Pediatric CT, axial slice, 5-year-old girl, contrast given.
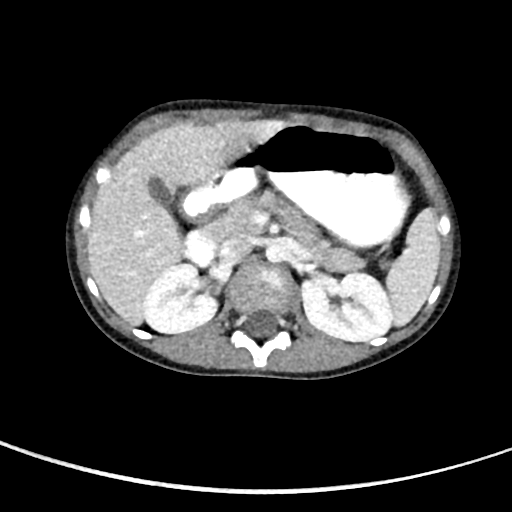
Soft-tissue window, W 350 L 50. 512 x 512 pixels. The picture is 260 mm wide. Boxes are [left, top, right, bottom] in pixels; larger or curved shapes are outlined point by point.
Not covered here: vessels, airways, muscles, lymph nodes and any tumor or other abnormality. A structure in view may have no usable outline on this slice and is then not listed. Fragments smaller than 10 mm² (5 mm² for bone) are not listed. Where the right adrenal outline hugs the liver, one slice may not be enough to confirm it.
Anatomy:
[{"structure": "liver", "location": ["outline 240,120 287,123 248,143 242,151 192,183 173,185 156,172 145,178 147,195 168,212 181,234 182,258 163,270 148,286 142,301 142,322 132,325 108,304 90,269 88,237 96,195 122,156 156,132 175,125 204,126"], "area": "area 39.9 cm²"},
{"structure": "right kidney", "location": ["outline 182,264 195,267 198,275 192,284 177,289 172,296 180,298 208,295 217,301 217,308 212,317 201,325 181,332 163,333 153,329 146,321 143,310 144,299 149,288 160,275 173,266"], "area": "area 8.7 cm²"},
{"structure": "gallbladder", "location": ["outline 155,174 165,179 172,189 172,199 167,203 158,203 149,195 147,191 146,181 151,175"], "area": "area 1.6 cm²"},
{"structure": "stomach", "location": ["outline 297,122 323,129 368,134 389,147 411,196 407,216 392,237 368,249 351,248 304,214 263,177 253,191 222,205 201,221 191,222 181,216 178,201 187,188 257,141"], "area": "area 42.7 cm²"},
{"structure": "duodenum", "location": ["outline 199,227 203,227 208,231 216,245 215,255 210,264 206,267 200,267 189,260 184,254 183,249 184,239 186,235 190,231"], "area": "area 2.6 cm²"},
{"structure": "pancreas", "location": ["outline 266,190 275,193 301,213 319,230 332,248 349,250 366,263 358,269 347,272 326,270 314,254 282,225 274,213 262,208 255,209 251,214 251,221 263,229 260,234 239,232 222,242 218,242 213,237 207,227 209,222 223,215 238,200 257,198"], "area": "area 10.5 cm²"},
{"structure": "vertebral canal", "location": ["outline 258,310 266,310 272,313 276,319 276,329 271,335 267,337 255,337 251,335 246,329 246,320 248,316"]},
{"structure": "left kidney", "location": ["outline 350,273 371,276 387,295 392,321 389,329 379,337 366,341 339,339 317,328 306,315 302,298 302,283 305,280 311,280 320,286 327,296 329,308 336,310 343,302 353,301 340,287 342,279"], "area": "area 11.2 cm²"},
{"structure": "spleen", "location": ["outline 430,207 436,214 439,236 437,270 419,309 409,321 395,327 392,303 386,287 387,273 380,263 384,260 394,260 401,255 412,223 422,211"], "area": "area 10.5 cm²"},
{"structure": "bone", "location": ["[80, 208, 89, 225]", "[88, 280, 97, 293]", "[97, 169, 109, 182]", "[135, 330, 149, 338]", "outline 236,332 244,334 259,347 263,346 282,332 287,334 289,338 289,343 286,347 282,349 273,349 268,354 263,365 256,365 249,350 245,347 238,347 233,342 232,337", "[266, 274, 278, 283]", "[372, 338, 384, 345]", "[429, 288, 439, 302]", "[439, 218, 449, 233]"]},
{"structure": "body surface (skin)", "location": ["outline 195,98 319,104 359,110 400,124 420,141 451,192 461,227 461,257 453,293 441,316 421,338 384,361 348,374 322,379 283,379 175,371 130,353 97,327 80,302 68,270 66,219 73,192 92,158 133,117 157,104"]}]